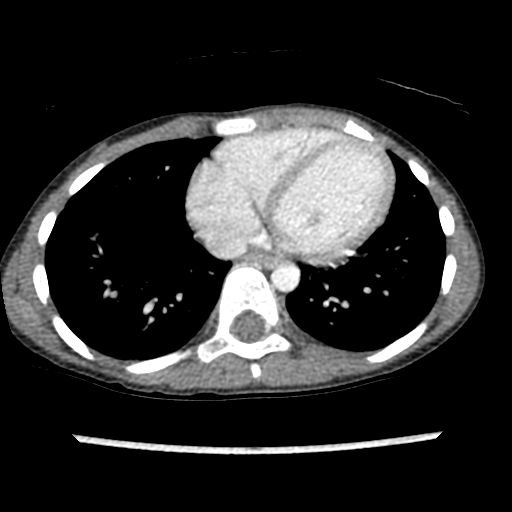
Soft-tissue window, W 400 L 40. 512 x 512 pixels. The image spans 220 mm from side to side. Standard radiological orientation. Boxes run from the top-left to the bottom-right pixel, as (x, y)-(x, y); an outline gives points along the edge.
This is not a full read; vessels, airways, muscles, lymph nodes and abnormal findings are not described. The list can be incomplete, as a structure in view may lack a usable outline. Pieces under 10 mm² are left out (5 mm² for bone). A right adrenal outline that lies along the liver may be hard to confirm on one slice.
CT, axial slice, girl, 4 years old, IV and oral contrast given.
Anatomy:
[{"structure": "right lung", "location": ["outline (185, 139) (214, 141) (188, 176) (183, 193) (183, 218) (191, 238) (224, 267) (217, 297) (197, 330) (177, 347) (150, 356) (122, 357) (107, 353) (75, 333) (56, 305) (46, 269) (48, 241) (69, 201) (105, 168) (144, 146) with a hole (108, 278) (119, 291) (114, 299) (102, 297) (103, 281) with a hole (178, 291) (183, 295) (182, 301) (162, 314) (160, 307) (172, 301) with a hole (155, 295) (159, 298) (156, 319) (147, 326) (140, 311)"]},
{"structure": "heart", "location": ["outline (286, 128) (332, 130) (370, 141) (381, 148) (393, 171) (391, 195) (383, 214) (359, 239) (330, 253) (300, 256) (261, 249) (253, 249) (238, 257) (215, 253) (197, 234) (188, 217) (186, 200) (196, 170) (227, 142)"]},
{"structure": "spinal canal", "location": ["(231, 311)-(267, 343)"]},
{"structure": "esophagus", "location": ["(249, 252)-(270, 266)"]},
{"structure": "left lung", "location": ["outline (395, 159) (402, 161) (425, 188) (437, 213) (444, 240) (437, 294) (423, 317) (391, 341) (365, 349) (337, 346) (301, 327) (288, 309) (287, 298) (304, 288) (321, 287) (327, 292) (330, 274) (363, 256) (363, 246) (385, 222) (392, 207) (397, 182) with a hole (327, 294) (345, 298) (350, 303) (349, 307) (335, 312) (324, 308) (322, 301)"]},
{"structure": "bones", "location": ["(33, 265)-(48, 303)", "(38, 212)-(55, 243)", "outline (55, 317) (58, 317) (71, 332) (84, 344) (88, 352) (92, 356) (91, 358) (85, 357) (76, 351) (61, 337) (53, 323)", "(69, 164)-(103, 193)", "outline (172, 354) (184, 355) (173, 363) (152, 372) (135, 373) (127, 368) (140, 362)", "outline (240, 267) (252, 267) (263, 275) (267, 290) (276, 304) (277, 321) (268, 327) (261, 314) (246, 308) (234, 316) (228, 329) (229, 333) (238, 341) (249, 344) (277, 334) (289, 345) (284, 350) (269, 351) (257, 358) (248, 358) (227, 351) (209, 361) (204, 361) (199, 357) (198, 348) (215, 336) (220, 322) (219, 307) (226, 279)", "(217, 116)-(254, 134)", "(252, 365)-(260, 376)", "(344, 120)-(373, 140)", "outline (422, 324) (425, 325) (422, 333) (414, 342) (406, 348) (382, 361) (373, 362) (368, 359) (370, 356) (380, 352)", "(409, 160)-(428, 184)", "(439, 206)-(454, 234)", "(442, 255)-(456, 293)"]},
{"structure": "skin surface", "location": ["outline (282, 103) (322, 104) (365, 115) (411, 144) (453, 187) (477, 232) (483, 253) (484, 279) (474, 309) (448, 339) (417, 361) (364, 381) (305, 394) (248, 396) (171, 396) (135, 391) (62, 368) (21, 342) (1, 305) (4, 301) (1, 249) (38, 196) (69, 163) (102, 140) (161, 116)"]}]